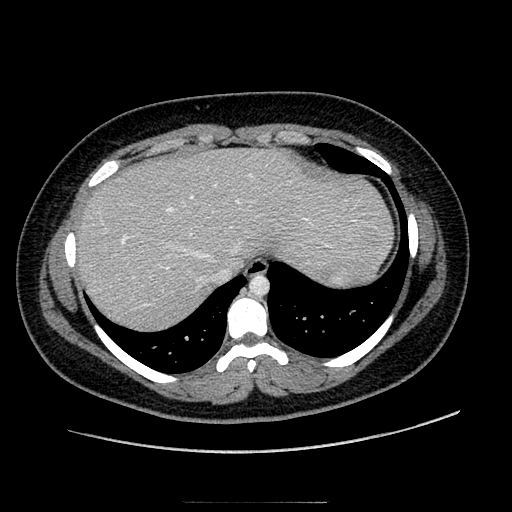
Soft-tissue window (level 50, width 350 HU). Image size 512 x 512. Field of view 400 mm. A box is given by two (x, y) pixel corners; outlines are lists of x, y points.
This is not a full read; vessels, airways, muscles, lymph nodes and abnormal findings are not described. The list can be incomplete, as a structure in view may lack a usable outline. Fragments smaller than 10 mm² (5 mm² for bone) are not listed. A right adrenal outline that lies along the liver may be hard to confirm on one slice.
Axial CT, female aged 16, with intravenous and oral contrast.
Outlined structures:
Vertebral canal: (240, 333)-(258, 346)
Right lung: outline (238, 276) (243, 277) (245, 282) (227, 306) (225, 330) (219, 347) (205, 362) (187, 371) (160, 371) (143, 363) (123, 349) (104, 330) (93, 313) (96, 310) (116, 326) (141, 334) (163, 332) (184, 321) (218, 288)
Left lung: outline (319, 144) (330, 144) (364, 158) (387, 175) (405, 215) (408, 252) (401, 288) (386, 317) (359, 344) (338, 355) (326, 356) (305, 353) (276, 334) (268, 309) (270, 265) (275, 262) (284, 264) (330, 290) (365, 288) (378, 281) (394, 263) (400, 249) (402, 225) (394, 197) (380, 177) (337, 169) (317, 149)
Esophagus: (244, 258)-(267, 277)
Liver: outline (242, 147) (284, 150) (323, 180) (362, 179) (369, 182) (385, 204) (393, 224) (393, 241) (381, 264) (372, 274) (363, 275) (353, 259) (345, 258) (325, 276) (315, 276) (276, 257) (256, 254) (245, 262) (237, 275) (215, 288) (189, 314) (169, 327) (139, 331) (105, 316) (86, 291) (78, 257) (80, 219) (95, 191) (114, 176) (138, 166) (215, 149)
Stomach: (327, 262)-(357, 286)
Bone: (65, 234)-(76, 265); outline (112, 161) (115, 162) (117, 165) (115, 171) (100, 182) (94, 185) (90, 185) (90, 180) (95, 173) (104, 164); outline (96, 327) (100, 328) (117, 346) (129, 356) (156, 372) (174, 378) (174, 380) (169, 382) (156, 382) (138, 373) (126, 365) (114, 355) (102, 341) (96, 331); outline (262, 343) (267, 343) (283, 352) (286, 355) (287, 362) (281, 364) (275, 358) (268, 354) (258, 354) (256, 356) (249, 358) (245, 356) (236, 356) (222, 371) (217, 370) (216, 368) (218, 361) (233, 346) (243, 345) (250, 348); (228, 298)-(266, 338); (247, 360)-(255, 371); outline (390, 318) (391, 319) (389, 325) (384, 334) (377, 343) (361, 357) (349, 365) (345, 366) (326, 365) (328, 362) (338, 358) (362, 344); outline (358, 148) (370, 150) (379, 155) (388, 163) (390, 171) (385, 171) (368, 159) (357, 149); (408, 215)-(418, 255)
Body surface (skin): outline (233, 92) (319, 92) (363, 104) (412, 135) (436, 161) (453, 187) (463, 210) (469, 237) (465, 295) (441, 348) (405, 381) (350, 405) (322, 413) (281, 421) (209, 425) (157, 417) (93, 395) (58, 375) (34, 346) (18, 305) (16, 254) (30, 208) (57, 164) (87, 134) (119, 114) (166, 100)